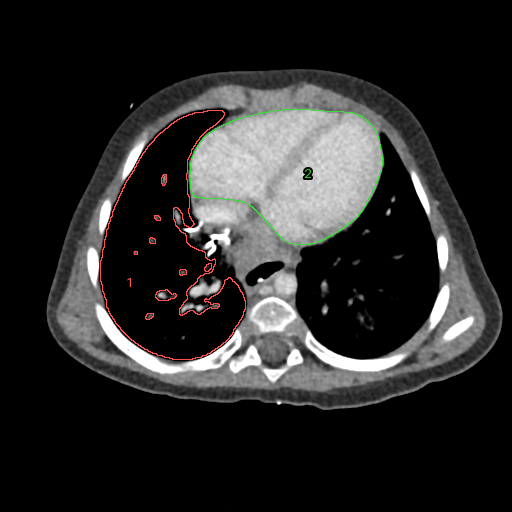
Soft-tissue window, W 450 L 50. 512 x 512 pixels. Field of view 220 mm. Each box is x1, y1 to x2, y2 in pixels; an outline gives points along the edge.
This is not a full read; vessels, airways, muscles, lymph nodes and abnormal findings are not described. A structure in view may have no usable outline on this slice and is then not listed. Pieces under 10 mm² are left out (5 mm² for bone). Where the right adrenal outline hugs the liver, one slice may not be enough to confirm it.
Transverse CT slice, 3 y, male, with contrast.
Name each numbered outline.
1: right lung
2: heart
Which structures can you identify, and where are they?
- Right lung: outline [207, 110, 222, 110, 224, 115, 199, 138, 187, 160, 188, 212, 194, 224, 191, 227, 184, 225, 182, 214, 176, 207, 173, 218, 185, 233, 186, 241, 204, 251, 208, 259, 214, 258, 215, 264, 211, 272, 201, 275, 187, 290, 187, 299, 179, 313, 193, 310, 199, 314, 209, 307, 216, 308, 217, 303, 210, 304, 204, 299, 216, 294, 228, 277, 242, 292, 245, 309, 229, 338, 210, 353, 192, 359, 172, 359, 144, 349, 115, 323, 102, 291, 100, 260, 112, 211, 142, 153, 160, 132, 177, 119] with a hole [166, 289, 176, 295, 159, 300, 156, 293]; 36.6 cm²
- Heart: outline [282, 109, 352, 112, 365, 118, 379, 139, 381, 171, 362, 211, 346, 226, 315, 243, 289, 243, 248, 204, 232, 199, 196, 197, 190, 189, 191, 158, 205, 135, 232, 120]; 35.4 cm²
- Esophagus: x1=242 y1=256 x2=288 y2=289; 1.8 cm²
- Spinal canal: x1=260 y1=333 x2=288 y2=364
- Left lung: outline [383, 134, 391, 140, 403, 160, 431, 223, 440, 285, 427, 320, 411, 339, 386, 355, 357, 359, 328, 349, 307, 328, 294, 303, 297, 285, 294, 271, 302, 247, 342, 229, 366, 205, 382, 167, 380, 138]; 36.1 cm²
- Bones: x1=87 y1=248 x2=98 y2=284; outline [97, 305, 106, 312, 115, 327, 127, 340, 161, 363, 169, 366, 183, 366, 189, 362, 199, 360, 212, 354, 228, 342, 237, 330, 240, 334, 241, 341, 239, 346, 218, 367, 203, 370, 188, 368, 172, 373, 161, 373, 149, 369, 137, 362, 111, 340, 98, 319, 96, 312]; x1=99 y1=200 x2=110 y2=232; x1=122 y1=142 x2=143 y2=177; x1=230 y1=346 x2=260 y2=372; x1=250 y1=297 x2=295 y2=331; x1=264 y1=368 x2=286 y2=381; x1=287 y1=349 x2=302 y2=366; outline [308, 332, 320, 345, 329, 351, 346, 358, 355, 360, 374, 360, 388, 358, 399, 354, 402, 354, 403, 357, 393, 365, 376, 371, 358, 371, 337, 367, 321, 359, 307, 346, 305, 340]; x1=412 y1=172 x2=429 y2=213; x1=430 y1=285 x2=449 y2=328; x1=437 y1=236 x2=448 y2=269; x1=444 y1=317 x2=473 y2=340
- Skin surface: outline [286, 68, 330, 70, 366, 80, 398, 99, 417, 119, 466, 218, 499, 301, 501, 323, 492, 346, 476, 363, 456, 375, 384, 401, 339, 409, 172, 397, 131, 387, 83, 365, 54, 337, 48, 322, 47, 304, 68, 226, 112, 135, 143, 101, 181, 80, 221, 71]